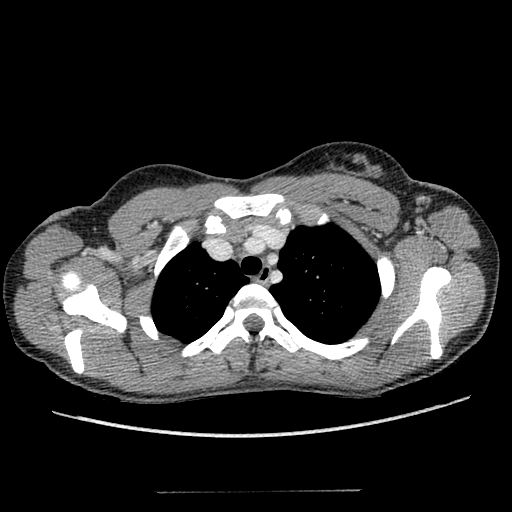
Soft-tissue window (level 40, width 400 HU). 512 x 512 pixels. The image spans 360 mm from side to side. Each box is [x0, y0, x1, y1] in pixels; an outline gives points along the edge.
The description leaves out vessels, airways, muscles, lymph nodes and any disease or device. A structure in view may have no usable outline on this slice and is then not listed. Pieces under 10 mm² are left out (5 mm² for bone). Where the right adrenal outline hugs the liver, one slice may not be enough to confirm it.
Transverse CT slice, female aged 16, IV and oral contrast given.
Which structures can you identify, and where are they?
Spinal canal: [244, 314, 263, 334]
Right lung: outline 193,244 213,262 235,263 244,281 227,300 220,316 200,335 186,340 159,329 154,321 153,302 164,269
Left lung: outline 328,225 344,232 359,246 374,265 379,282 377,300 365,320 347,338 337,342 321,341 303,332 285,315 271,291 284,278 278,264 290,234 301,226 319,228
Esophagus: [258, 264, 269, 282]
Right breast: outline 149,165 178,166 205,175 214,181 184,187 160,187 150,189 124,200 111,200 105,197 109,189 123,176
Left breast: outline 332,142 363,143 388,154 416,185 418,192 414,201 403,200 374,181 346,173 300,174 274,171 276,167 303,152
Bones: outline 90,285 95,286 100,301 107,308 117,312 124,317 126,326 123,331 119,332 111,326 101,324 84,315 69,314 64,310 63,303 67,298 84,291; [64, 274, 78, 288]; [64, 329, 84, 373]; [140, 316, 157, 339]; outline 177,226 179,226 186,233 188,238 187,243 182,249 173,255 156,274 154,272 154,268 158,256 161,253 171,233; outline 228,307 234,312 250,307 266,307 271,312 273,323 286,332 287,330 274,313 274,309 278,307 283,316 304,336 321,344 337,345 356,339 365,339 366,342 356,352 338,359 330,359 302,347 291,352 269,334 260,338 259,333 265,322 253,312 242,320 242,325 248,333 247,340 236,336 219,353 205,347 196,354 184,355 184,349 203,336 220,320; [205, 215, 225, 233]; [215, 194, 283, 218]; outline 250,284 258,284 265,288 276,304 271,307 265,300 258,298 254,295 248,295 245,298 242,298 235,305 235,296 244,286; [276, 209, 290, 224]; [318, 214, 327, 223]; [377, 258, 394, 296]; outline 432,267 443,268 447,270 451,276 449,283 441,287 436,295 436,301 442,316 438,328 438,338 442,352 437,358 431,356 431,332 426,320 422,317 414,321 393,343 392,342 392,338 397,329 417,308 420,300 419,289 421,280 423,275
Skin surface: outline 337,141 377,147 393,157 412,177 456,192 474,208 493,236 499,257 499,273 491,317 478,342 445,370 373,397 335,397 276,390 171,403 134,403 89,393 70,385 18,346 1,295 1,278 15,250 52,214 90,204 122,176 143,166 173,164 214,176 247,178 275,168 315,146